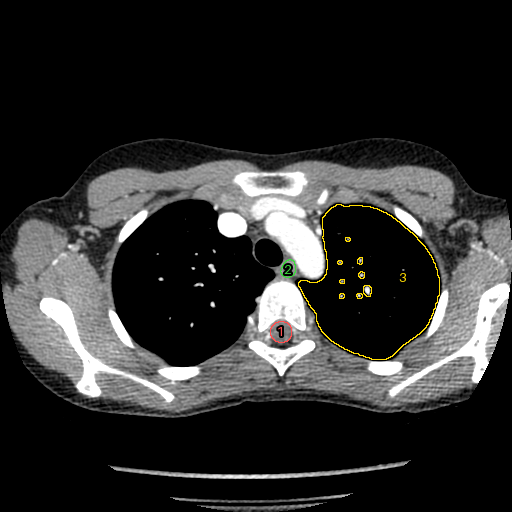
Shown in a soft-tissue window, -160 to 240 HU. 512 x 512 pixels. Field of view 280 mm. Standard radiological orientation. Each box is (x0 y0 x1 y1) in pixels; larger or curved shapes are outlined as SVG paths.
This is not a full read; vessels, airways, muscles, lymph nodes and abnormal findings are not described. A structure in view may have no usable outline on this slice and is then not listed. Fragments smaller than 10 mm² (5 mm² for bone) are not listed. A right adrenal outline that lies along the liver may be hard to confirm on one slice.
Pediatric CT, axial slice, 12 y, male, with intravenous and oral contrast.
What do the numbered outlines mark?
1: vertebral canal
2: esophagus
3: left lung
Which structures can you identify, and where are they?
Vertebral canal: outline M278 321L287 322L291 327V336L287 341H275L270 335L271 326Z
Right lung: outline M190 200L205 202L211 207L216 214L217 231L222 236L248 238L251 254L267 266L273 276L254 297L252 310L245 316L240 333L229 345L197 363L177 365L144 347L130 334L116 307L112 277L121 247L140 226L163 208Z
Left lung: outline M336 204L370 206L391 215L425 246L437 269L439 295L428 324L386 359H371L331 341L318 326L316 314L298 286L300 280L316 282L326 273L322 217Z
Esophagus: (280 259 295 277)
Bone: outline M46 297L60 300L70 308L80 341L94 358L110 368L155 384L169 392L173 398L167 401L158 392L131 377L121 373L101 370L94 374V380L100 393L96 396H92L80 391L77 384L83 375V362L68 341L63 328L40 309V302Z; outline M110 310L113 311L119 319L130 339L133 346L132 347L126 345L118 337L109 317Z; outline M143 210L147 213L145 218L123 240L120 241L119 235L123 227L130 219Z; outline M164 367H196L198 369V372L195 375L185 379L172 380L163 376L159 372V370Z; outline M243 172H252L257 174L261 173L264 176L281 173L285 174L301 172L304 175L303 176L306 180V183L302 186L301 191L296 195H288L284 193H261L258 195L250 196L234 181L235 177Z; outline M304 340H311L315 345L313 349L292 362L281 375L271 363L256 353L249 346L250 342L252 341H260L268 347L276 348L279 350H285L298 345Z; outline M280 281L292 284L301 296L305 323V329L303 330L298 329L282 317L274 320L263 331L258 329L260 299L270 285Z; (318 191 327 203); outline M386 361L399 362L401 364V367L398 371L389 375L377 374L369 369V365L371 362Z; outline M501 283H505L508 286L507 297L495 310L491 318V327L485 343L486 365L480 369L482 370L480 377L473 381L472 375L476 363L475 360L471 355H462L430 370L394 395H390V390L393 387L455 353L469 341L475 329L479 301L482 294Z; (395 208 421 235); outline M444 291L447 292L448 296L444 315L437 328L430 335H428V331L432 323L438 302Z
Body surface (skin): outline M155 138L180 139L268 154L365 138L408 140L437 150L474 188L500 200L510 212V302L487 365L466 399L447 409L421 413H377L315 401H262L187 417L160 418L88 410L65 401L45 387L22 359L1 301V230L30 205L67 189L104 152L130 142Z